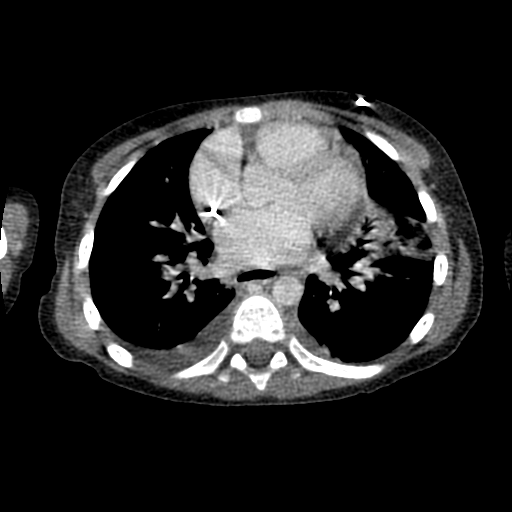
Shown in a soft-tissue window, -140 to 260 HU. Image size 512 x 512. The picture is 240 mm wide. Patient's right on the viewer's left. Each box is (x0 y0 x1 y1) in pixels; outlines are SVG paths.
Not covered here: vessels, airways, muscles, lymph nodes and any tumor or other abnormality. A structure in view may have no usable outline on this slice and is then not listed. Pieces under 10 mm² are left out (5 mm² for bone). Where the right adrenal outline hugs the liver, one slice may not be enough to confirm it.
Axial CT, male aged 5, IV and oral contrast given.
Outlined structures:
[{"structure": "spinal canal", "location": ["outline M258 338L269 345L271 349V354L269 359L264 364L256 366L250 364L247 361L245 350L246 347L253 340Z"]},
{"structure": "right lung", "location": ["outline M197 130L205 131V134L193 152L186 176L187 193L196 219L175 211L168 223L156 217L147 223L178 238L186 248L207 240L211 249L207 255L188 249L179 261H174L168 253H155L149 257L157 266L150 277L167 284L160 299L170 307L178 294L183 297V304H192L196 300L198 285L210 280H215L221 289L232 295L191 337L166 347L142 345L115 331L94 301L90 260L96 226L109 198L141 159L166 140Z"]},
{"structure": "left lung", "location": ["outline M391 251L420 252L432 262L431 289L425 308L407 336L390 351L366 361H344L320 343L300 321L298 308L306 280L314 275L339 290L347 284L363 289L372 274V262Z", "(332 250 363 268)", "outline M343 130H351L371 142L391 159L410 181L423 210L424 218L420 221L408 219L411 226L409 235L399 232L400 226L396 216L370 195L364 160L359 151L344 137Z"]},
{"structure": "heart", "location": ["outline M280 119L310 121L336 130L361 160L365 176L363 197L349 226L315 255L288 264H238L218 249L202 224L190 195V165L201 143L218 128Z"]},
{"structure": "esophagus", "location": ["outline M250 267L274 268L278 270L279 274L274 281L244 287L238 286L234 281L235 274L240 270Z"]},
{"structure": "bones", "location": ["(0 229 7 257)", "(76 230 93 268)", "(83 297 100 329)", "outline M132 161V166L115 188L109 193L104 194L103 192L110 183L112 178L119 170Z", "(108 344 131 367)", "outline M223 341L227 347V350L222 359L211 372L190 377H179L177 375L180 372L211 355Z", "(220 374 229 382)", "(230 354 246 370)", "outline M254 295L267 298L278 311L284 335L281 339L270 341L258 336L243 342L232 339L231 334L234 330L233 323L236 312L243 301Z", "(236 108 260 123)", "(250 373 269 389)", "(270 352 286 369)", "outline M292 338H294L305 350L318 358L350 366H380L381 369L377 373L364 378H348L335 376L308 369L300 363L291 351L290 341Z", "outline M368 132L376 136H379L391 145L396 151L398 158L394 159L388 155L367 135Z", "(410 313 433 342)", "(419 191 437 221)", "(434 254 448 284)"]},
{"structure": "skin surface", "location": ["outline M19 191L30 195L38 205L43 219L44 232L19 287L12 295L5 296L1 295L0 282V228L3 213L1 208L13 193Z", "outline M298 90L344 91L390 104L423 125L446 151L469 202L485 262L480 310L457 348L438 363L374 391L323 402L256 406L204 405L145 395L116 385L55 351L42 332L38 310L53 269L50 226L64 181L81 154L117 126L159 108L197 100Z", "(503 242 511 270)"]}]